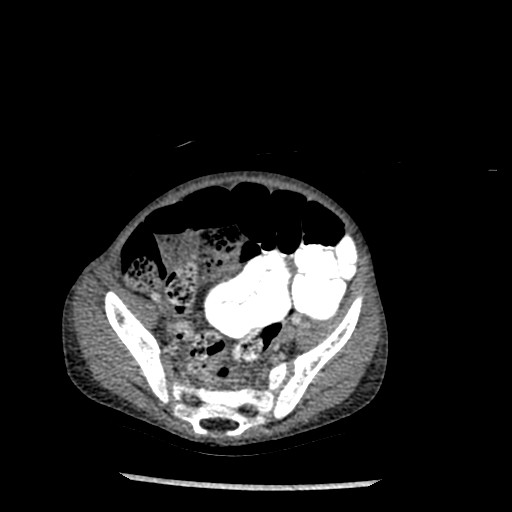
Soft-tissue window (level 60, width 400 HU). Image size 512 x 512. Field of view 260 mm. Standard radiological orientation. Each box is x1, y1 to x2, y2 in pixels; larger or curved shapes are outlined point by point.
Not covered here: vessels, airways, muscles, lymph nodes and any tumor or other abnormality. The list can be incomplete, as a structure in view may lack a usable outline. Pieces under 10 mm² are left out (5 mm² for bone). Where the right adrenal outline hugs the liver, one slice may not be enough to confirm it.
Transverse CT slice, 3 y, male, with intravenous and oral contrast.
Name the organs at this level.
Large intestine and small intestine.
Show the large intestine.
Outline [241, 181, 264, 182, 272, 191, 276, 188, 299, 191, 308, 200, 318, 201, 332, 209, 343, 221, 345, 231, 334, 245, 302, 241, 291, 253, 281, 249, 260, 251, 236, 274, 206, 293, 203, 315, 210, 325, 228, 338, 242, 338, 256, 328, 281, 322, 280, 333, 244, 384, 216, 388, 197, 381, 183, 357, 169, 343, 160, 307, 122, 281, 119, 253, 129, 234, 154, 208, 176, 202, 196, 188, 216, 185, 230, 189].
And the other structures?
Small intestine: outline [347, 235, 355, 246, 357, 264, 345, 284, 338, 307, 327, 319, 319, 320, 290, 307, 281, 319, 253, 327, 241, 336, 228, 336, 207, 318, 205, 301, 208, 293, 235, 278, 259, 254, 266, 251, 293, 254, 303, 243, 336, 247]
Skeleton: outline [108, 292, 113, 292, 155, 339, 159, 348, 158, 356, 164, 374, 167, 393, 166, 402, 153, 391, 140, 365, 110, 324, 105, 310, 105, 299]; outline [175, 384, 180, 386, 188, 385, 189, 388, 193, 388, 196, 391, 203, 389, 209, 392, 238, 392, 246, 389, 254, 390, 258, 393, 269, 392, 273, 396, 272, 406, 269, 410, 261, 412, 253, 403, 245, 402, 236, 407, 226, 405, 226, 408, 244, 418, 260, 416, 263, 418, 263, 422, 251, 425, 239, 434, 229, 435, 227, 432, 236, 430, 240, 423, 225, 415, 211, 415, 203, 417, 198, 421, 199, 426, 206, 431, 206, 433, 198, 433, 189, 421, 175, 414, 175, 409, 178, 404, 186, 407, 201, 408, 207, 403, 193, 392, 187, 393, 181, 391, 177, 399, 173, 393]; x1=269 y1=363 x2=286 y2=389; outline [357, 298, 361, 299, 360, 309, 354, 329, 346, 342, 318, 370, 293, 408, 285, 415, 276, 417, 274, 408, 280, 392, 295, 373, 294, 361, 299, 356, 325, 341, 340, 326]
Outer skin contour: outline [228, 173, 267, 173, 293, 180, 320, 195, 358, 229, 371, 255, 383, 307, 387, 360, 376, 393, 351, 415, 283, 439, 220, 448, 187, 441, 86, 396, 74, 384, 66, 368, 62, 315, 68, 293, 81, 272, 161, 199, 187, 184]